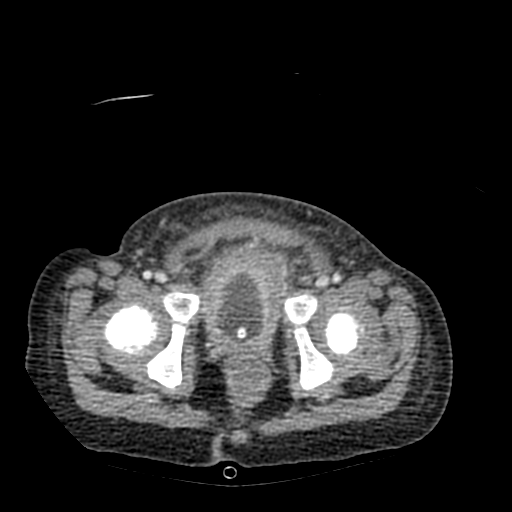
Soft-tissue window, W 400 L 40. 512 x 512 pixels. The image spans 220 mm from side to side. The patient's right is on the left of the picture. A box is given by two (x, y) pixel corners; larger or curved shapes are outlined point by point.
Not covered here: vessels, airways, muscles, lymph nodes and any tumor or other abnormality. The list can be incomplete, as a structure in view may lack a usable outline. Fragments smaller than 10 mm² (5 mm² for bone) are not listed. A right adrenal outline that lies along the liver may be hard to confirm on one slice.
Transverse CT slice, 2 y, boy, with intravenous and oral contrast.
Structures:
Urinary bladder: outline (242, 262) (251, 264) (260, 273) (267, 300) (267, 322) (264, 335) (257, 344) (248, 348) (237, 348) (223, 341) (215, 332) (211, 318) (212, 303) (218, 287) (225, 276); 7.1 cm². Rectum: (223, 353)-(269, 409); 3.9 cm². The right femoral head is at (105, 305)-(156, 353); 3.6 cm². The left femoral head is at (325, 312)-(358, 352); 2.1 cm². Other bones: outline (174, 324) (179, 324) (185, 328) (180, 354) (180, 368) (182, 377) (179, 384) (169, 388) (148, 375) (147, 364) (168, 345) (172, 335) (172, 326); (163, 292)-(199, 323); (285, 295)-(316, 324); outline (300, 327) (303, 327) (306, 330) (313, 346) (326, 358) (333, 368) (328, 380) (310, 389) (303, 388) (300, 383) (301, 357) (294, 332) (297, 328). Skin surface at outline (218, 191) (273, 194) (324, 209) (351, 225) (428, 286) (443, 312) (452, 350) (449, 396) (440, 418) (430, 431) (402, 447) (339, 461) (272, 467) (189, 467) (100, 451) (83, 443) (67, 428) (39, 391) (27, 364) (28, 310) (40, 274) (65, 251) (110, 249) (139, 218) (158, 206) (186, 196).